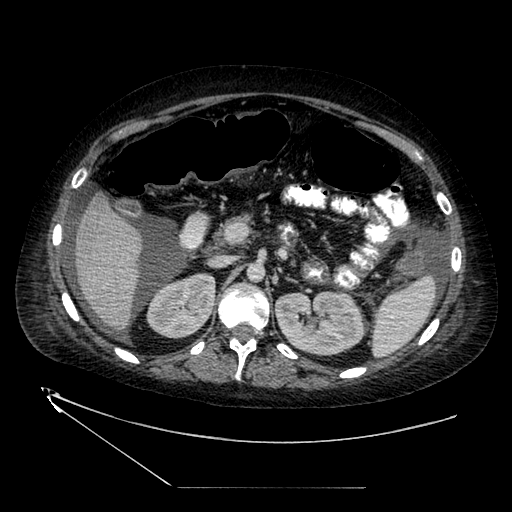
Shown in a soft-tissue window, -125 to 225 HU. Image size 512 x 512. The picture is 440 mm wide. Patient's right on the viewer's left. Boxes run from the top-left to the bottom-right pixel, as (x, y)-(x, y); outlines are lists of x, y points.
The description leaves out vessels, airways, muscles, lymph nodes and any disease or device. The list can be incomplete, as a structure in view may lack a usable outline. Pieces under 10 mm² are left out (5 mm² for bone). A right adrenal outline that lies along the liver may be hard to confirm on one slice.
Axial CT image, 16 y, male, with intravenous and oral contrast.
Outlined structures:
| Structure | Location |
|---|---|
| Liver | outline (99, 190) (109, 209) (131, 225) (141, 241) (129, 325) (124, 332) (109, 327) (94, 313) (78, 279) (78, 228) (89, 200) |
| Large intestine | outline (266, 106) (285, 111) (292, 125) (291, 137) (274, 162) (229, 177) (216, 185) (189, 180) (175, 189) (149, 190) (133, 199) (109, 186) (107, 170) (113, 155) (146, 132) (189, 114) (214, 119) (230, 112); outline (323, 116) (339, 118) (395, 152) (403, 162) (399, 178) (374, 194) (338, 191) (322, 183) (310, 168) (308, 148) (311, 129); outline (413, 251) (419, 251) (424, 256) (425, 266) (423, 269) (417, 273) (410, 275) (399, 275) (396, 273) (393, 269) (395, 262) (403, 254) |
| Gallbladder | outline (120, 198) (125, 198) (139, 203) (142, 207) (141, 214) (138, 216) (131, 216) (116, 209) (114, 207) (114, 204) |
| Right kidney | outline (199, 273) (211, 275) (215, 282) (213, 307) (207, 319) (195, 331) (181, 337) (167, 337) (155, 331) (147, 320) (148, 307) (155, 294) (172, 282) |
| Duodenum | outline (196, 211) (208, 212) (211, 216) (211, 221) (201, 245) (196, 249) (187, 250) (182, 247) (178, 237) (186, 217) (192, 212) |
| Pancreas | outline (241, 213) (248, 214) (251, 217) (249, 219) (233, 219) (228, 222) (222, 229) (222, 238) (227, 246) (224, 249) (214, 252) (209, 251) (208, 245) (213, 238) (219, 224) (224, 219) |
| Spinal canal | outline (242, 322) (249, 324) (253, 331) (252, 337) (245, 342) (239, 341) (231, 334) (233, 327) |
| Left kidney | outline (324, 291) (338, 291) (349, 296) (359, 309) (363, 326) (363, 333) (358, 342) (337, 353) (327, 355) (311, 353) (294, 346) (282, 332) (275, 313) (276, 300) (281, 296) (303, 293) (312, 301) (317, 294) with a hole (312, 304) (316, 310) (310, 314) (307, 310) |
| Small intestine | outline (283, 221) (294, 222) (298, 228) (298, 243) (289, 253) (281, 244) (276, 234) (277, 226); outline (294, 182) (312, 183) (338, 195) (364, 198) (379, 195) (397, 184) (403, 186) (411, 219) (391, 231) (390, 239) (379, 246) (383, 253) (381, 259) (355, 289) (311, 286) (301, 280) (297, 271) (305, 258) (322, 260) (330, 272) (344, 263) (348, 253) (363, 240) (364, 220) (361, 217) (346, 217) (333, 209) (322, 211) (283, 205) (280, 191) (285, 184) |
| Spleen | outline (430, 275) (434, 280) (434, 296) (429, 312) (421, 326) (399, 348) (382, 357) (374, 357) (372, 355) (374, 324) (385, 297) (420, 278) |
| Skeleton | outline (57, 224) (60, 225) (62, 229) (62, 234) (60, 242) (57, 245) (55, 245) (52, 242) (52, 234) (53, 229); outline (64, 293) (66, 293) (69, 296) (74, 305) (79, 317) (78, 320) (72, 318) (66, 311) (62, 302) (62, 295); outline (82, 169) (85, 170) (86, 175) (83, 181) (77, 187) (73, 187) (72, 179) (74, 175) (79, 170); outline (116, 348) (131, 353) (135, 356) (138, 362) (134, 363) (121, 358) (115, 352); (190, 341)-(204, 354); outline (243, 282) (254, 284) (257, 289) (262, 292) (269, 304) (267, 322) (258, 330) (247, 322) (240, 322) (229, 328) (220, 319) (218, 307) (223, 299) (224, 293) (228, 289); outline (233, 338) (242, 345) (244, 345) (251, 339) (253, 339) (256, 342) (256, 348) (248, 353) (245, 357) (239, 375) (239, 379) (235, 377) (238, 366) (238, 354) (229, 345) (230, 340); outline (281, 343) (286, 345) (297, 357) (289, 358) (285, 356) (277, 348) (277, 346); outline (355, 367) (364, 367) (366, 369) (362, 374) (356, 377) (344, 378) (340, 376) (340, 374) (343, 371); outline (435, 319) (439, 321) (437, 329) (429, 339) (419, 344) (418, 342) (420, 337) (427, 327); outline (440, 192) (446, 197) (451, 207) (451, 211) (447, 214) (442, 210) (436, 198); outline (455, 247) (458, 248) (461, 252) (461, 263) (457, 271) (455, 271) (451, 266) (451, 253) |
| Outer skin contour | outline (219, 64) (293, 66) (357, 80) (404, 106) (437, 139) (455, 164) (479, 209) (489, 237) (497, 278) (499, 299) (495, 325) (487, 344) (470, 363) (432, 387) (390, 401) (327, 409) (239, 409) (133, 389) (50, 359) (30, 343) (16, 311) (16, 270) (34, 202) (61, 154) (96, 115) (129, 92) (177, 72) |